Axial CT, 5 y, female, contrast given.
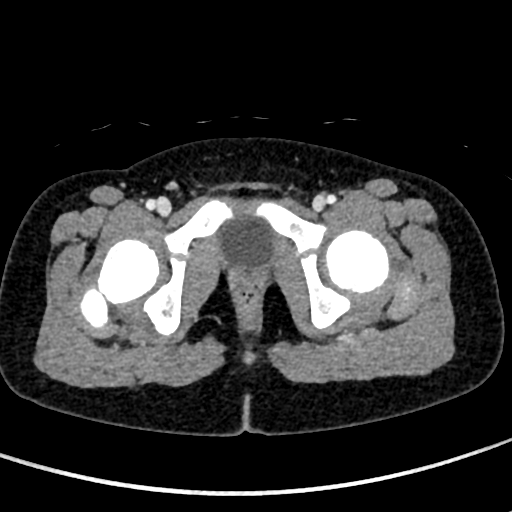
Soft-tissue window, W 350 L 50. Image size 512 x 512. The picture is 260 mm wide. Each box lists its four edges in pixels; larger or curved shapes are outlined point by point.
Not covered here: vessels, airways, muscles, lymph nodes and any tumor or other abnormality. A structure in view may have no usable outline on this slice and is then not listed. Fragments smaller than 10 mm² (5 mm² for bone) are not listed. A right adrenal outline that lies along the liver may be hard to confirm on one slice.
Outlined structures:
- Upper right femur: outline (122, 240) (138, 240) (149, 246) (157, 258) (158, 275) (150, 289) (136, 297) (118, 303) (106, 300) (106, 320) (102, 327) (97, 328) (85, 319) (80, 308) (80, 300) (88, 289) (99, 284) (98, 279) (106, 254) (113, 245); area 9.9 cm²
- Bladder: outline (239, 214) (261, 216) (270, 225) (274, 236) (275, 251) (272, 261) (268, 264) (254, 269) (240, 269) (230, 267) (221, 260) (217, 247) (218, 229) (227, 219); area 7.1 cm²
- Rectum: outline (239, 286) (246, 286) (257, 290) (259, 293) (259, 298) (257, 302) (250, 306) (238, 303) (234, 298) (234, 293) (236, 288); area 1.1 cm²
- Head of the left femur: outline (350, 230) (358, 230) (375, 237) (386, 250) (388, 273) (385, 280) (373, 289) (367, 291) (343, 289) (330, 274) (327, 263) (328, 248) (337, 236); area 8.0 cm²
- Remaining bones: outline (174, 259) (182, 262) (184, 265) (179, 302) (179, 322) (175, 329) (170, 333) (162, 333) (156, 328) (146, 312) (144, 305) (150, 296) (170, 280) (172, 275) (172, 261); outline (211, 201) (223, 203) (230, 211) (229, 216) (211, 234) (192, 239) (185, 252) (177, 254) (172, 252) (166, 242) (167, 237) (182, 227) (200, 208); outline (264, 204) (274, 204) (280, 206) (303, 220) (321, 226) (324, 231) (318, 245) (301, 251) (291, 238) (278, 232) (270, 222) (258, 212) (259, 208); outline (310, 255) (315, 258) (317, 274) (321, 283) (346, 298) (349, 303) (348, 308) (342, 314) (324, 327) (318, 327) (312, 321) (310, 295) (302, 265) (303, 260)
- Body surface (skin): outline (240, 136) (288, 138) (328, 146) (421, 174) (454, 194) (473, 218) (487, 246) (503, 309) (503, 348) (490, 376) (472, 391) (455, 399) (369, 425) (306, 435) (240, 435) (210, 439) (146, 433) (83, 420) (36, 405) (2, 383) (1, 264) (34, 200) (50, 185) (72, 174) (127, 166) (195, 140)